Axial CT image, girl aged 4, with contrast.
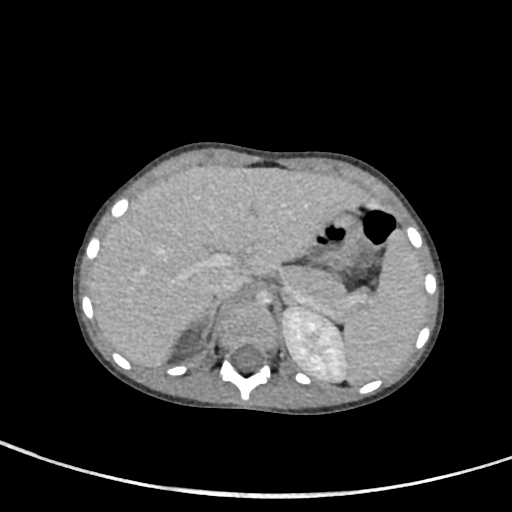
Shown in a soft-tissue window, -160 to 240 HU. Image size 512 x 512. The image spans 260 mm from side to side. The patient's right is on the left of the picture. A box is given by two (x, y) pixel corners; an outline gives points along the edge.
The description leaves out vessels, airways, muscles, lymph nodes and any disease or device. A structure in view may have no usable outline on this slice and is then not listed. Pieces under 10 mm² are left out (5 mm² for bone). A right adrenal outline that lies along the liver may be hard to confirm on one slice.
Structures:
The liver is at outline (197, 168) (261, 169) (326, 176) (354, 185) (379, 204) (357, 203) (334, 213) (293, 257) (278, 263) (267, 273) (229, 273) (216, 279) (211, 286) (209, 303) (180, 331) (167, 359) (158, 365) (143, 365) (122, 355) (102, 332) (91, 300) (92, 273) (106, 235) (134, 201) (159, 182). The right adrenal gland is at (202, 300)-(220, 341). Spinal canal: (232, 345)-(259, 371). Pancreas: outline (290, 267) (314, 268) (337, 273) (343, 283) (347, 301) (351, 305) (360, 302) (363, 304) (363, 307) (342, 322) (336, 320) (332, 309) (318, 303) (282, 280) (280, 276) (281, 272). Left kidney at outline (290, 305) (311, 308) (336, 326) (346, 363) (346, 374) (343, 380) (331, 382) (316, 379) (305, 372) (291, 356) (282, 330) (282, 315). Stomach: outline (342, 212) (350, 213) (359, 220) (362, 234) (374, 249) (372, 265) (360, 273) (325, 268) (300, 255) (301, 250) (312, 236) (328, 220). Large intestine: outline (360, 205) (387, 210) (397, 219) (397, 227) (389, 235) (384, 244) (384, 250) (381, 255) (381, 266) (378, 273) (378, 284) (373, 291) (368, 286) (362, 286) (349, 291) (342, 278) (342, 274) (359, 275) (369, 271) (375, 264) (377, 258) (377, 251) (374, 243) (364, 233) (361, 219) (353, 212) (353, 210). Spleen: outline (398, 230) (417, 256) (423, 273) (426, 299) (423, 322) (409, 357) (399, 368) (362, 384) (351, 385) (348, 382) (343, 333) (349, 319) (369, 305) (380, 284) (388, 240). Skeleton at (82, 297)-(92, 317); (87, 239)-(99, 258); (112, 200)-(127, 216); (113, 353)-(129, 368); (168, 366)-(185, 375); outline (225, 361) (227, 361) (230, 364) (236, 373) (245, 379) (258, 373) (264, 366) (268, 367) (269, 376) (266, 378) (266, 381) (264, 383) (260, 383) (251, 389) (247, 399) (244, 399) (241, 395) (239, 388) (234, 383) (222, 378) (222, 374) (220, 372); (296, 373)-(309, 383); (360, 381)-(380, 393); (407, 228)-(421, 247); (416, 328)-(428, 347); (425, 274)-(435, 293). The outer skin contour is at outline (198, 142) (220, 142) (272, 151) (344, 154) (369, 164) (397, 187) (429, 233) (443, 276) (443, 315) (439, 332) (429, 354) (409, 380) (385, 397) (366, 405) (332, 413) (301, 415) (195, 407) (165, 401) (123, 382) (96, 358) (84, 339) (73, 301) (74, 265) (84, 234) (105, 200) (142, 167) (165, 152).